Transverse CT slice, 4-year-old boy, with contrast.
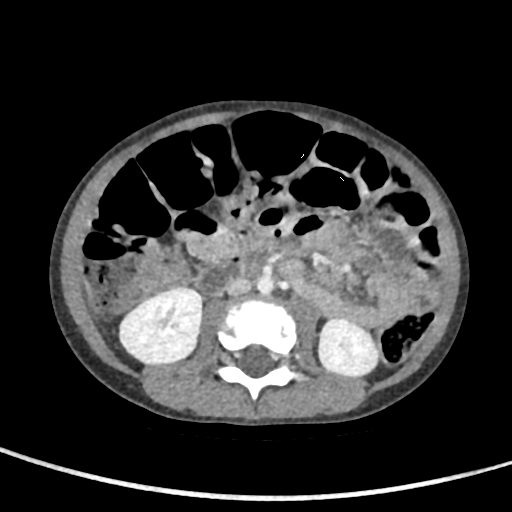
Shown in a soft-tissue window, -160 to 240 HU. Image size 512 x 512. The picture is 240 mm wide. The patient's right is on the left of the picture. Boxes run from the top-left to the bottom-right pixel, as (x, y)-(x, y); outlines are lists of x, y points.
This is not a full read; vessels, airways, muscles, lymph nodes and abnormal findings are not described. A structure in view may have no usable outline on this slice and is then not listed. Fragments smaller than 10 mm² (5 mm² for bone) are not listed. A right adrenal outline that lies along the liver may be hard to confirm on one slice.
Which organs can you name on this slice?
Large intestine, right kidney, small intestine, duodenum and left kidney.
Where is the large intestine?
Outline (259, 109) (292, 112) (320, 123) (324, 129) (310, 155) (287, 181) (284, 191) (259, 205) (247, 220) (237, 226) (228, 223) (220, 212) (219, 204) (225, 195) (177, 213) (162, 236) (147, 238) (187, 258) (187, 283) (147, 297) (115, 319) (106, 320) (98, 316) (82, 283) (79, 256) (86, 228) (93, 218) (98, 217) (96, 203) (106, 182) (127, 159) (160, 136) (205, 123) (229, 127) (235, 118); outline (426, 309) (433, 310) (435, 312) (435, 318) (421, 341) (400, 364) (395, 366) (385, 364) (381, 358) (378, 346) (378, 332) (380, 329) (390, 319) (399, 314).
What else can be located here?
Right kidney: outline (174, 288) (188, 288) (201, 298) (201, 319) (195, 346) (187, 355) (173, 362) (141, 361) (123, 345) (119, 335) (120, 324) (124, 317) (141, 303)
Small intestine: outline (328, 129) (353, 134) (377, 148) (425, 196) (443, 250) (444, 285) (435, 306) (396, 313) (377, 325) (366, 326) (348, 317) (328, 315) (299, 295) (280, 273) (283, 253) (279, 249) (235, 251) (200, 260) (192, 256) (174, 234) (176, 218) (199, 208) (208, 210) (233, 228) (249, 222) (262, 207) (285, 193) (290, 180) (305, 165)
Duodenum: outline (238, 253) (255, 254) (263, 259) (264, 263) (256, 275) (235, 277) (231, 279) (221, 291) (213, 295) (208, 295) (198, 288) (196, 284) (196, 277) (205, 266) (223, 256)
Left kidney: outline (333, 318) (348, 320) (360, 327) (369, 336) (377, 349) (378, 355) (377, 361) (371, 370) (362, 375) (346, 375) (331, 371) (323, 365) (318, 351) (320, 335) (324, 325)
Bones: outline (249, 301) (261, 301) (280, 306) (290, 316) (295, 327) (295, 342) (286, 354) (275, 352) (261, 343) (249, 343) (239, 349) (231, 350) (220, 341) (219, 332) (232, 337) (236, 336) (234, 329) (226, 323) (230, 310) (234, 307) (239, 310) (243, 303); outline (228, 366) (238, 368) (251, 378) (261, 378) (271, 371) (283, 366) (285, 366) (290, 372) (292, 372) (296, 376) (293, 376) (283, 385) (268, 384) (263, 386) (258, 391) (257, 396) (253, 398) (249, 389) (246, 386) (239, 382) (226, 381) (220, 375) (219, 370)
Skin surface: outline (217, 101) (241, 101) (263, 106) (312, 105) (352, 116) (410, 150) (429, 169) (448, 196) (461, 224) (468, 253) (469, 285) (465, 310) (455, 338) (438, 366) (419, 386) (393, 404) (365, 417) (340, 423) (248, 426) (179, 421) (144, 409) (112, 391) (86, 369) (66, 341) (52, 306) (49, 260) (58, 220) (74, 189) (109, 150) (131, 134) (179, 110)